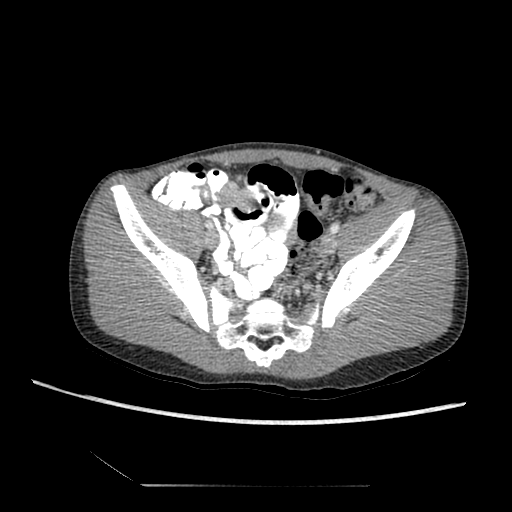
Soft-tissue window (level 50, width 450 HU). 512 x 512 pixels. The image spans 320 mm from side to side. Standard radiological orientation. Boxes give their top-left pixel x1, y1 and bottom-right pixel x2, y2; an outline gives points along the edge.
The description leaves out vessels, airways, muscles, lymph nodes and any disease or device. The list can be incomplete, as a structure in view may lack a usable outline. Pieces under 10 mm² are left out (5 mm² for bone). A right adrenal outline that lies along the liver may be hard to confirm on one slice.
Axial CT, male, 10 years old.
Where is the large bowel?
Outline [305, 168, 324, 168, 338, 174, 362, 177, 378, 193, 379, 198, 373, 205, 360, 210, 346, 209, 342, 199, 328, 206, 322, 220, 326, 229, 315, 243, 317, 251, 327, 258, 289, 296, 284, 296, 272, 286, 288, 266, 288, 249, 299, 242, 295, 226, 299, 212, 307, 206, 300, 185].
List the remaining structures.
- Small bowel: outline [193, 160, 227, 171, 241, 185, 247, 169, 257, 162, 273, 162, 295, 177, 299, 195, 299, 207, 293, 223, 295, 242, 286, 248, 283, 269, 254, 302, 242, 300, 234, 290, 234, 280, 211, 269, 212, 252, 221, 241, 215, 221, 194, 209, 166, 205, 150, 194, 153, 185, 165, 173]
- Bone: outline [114, 185, 125, 187, 141, 218, 159, 239, 193, 262, 207, 301, 209, 331, 198, 326, 184, 303, 176, 296, 168, 280, 128, 237, 111, 189]; outline [212, 286, 234, 304, 227, 313, 227, 320, 233, 324, 247, 313, 246, 309, 254, 302, 271, 299, 283, 307, 282, 313, 292, 324, 308, 326, 307, 322, 317, 305, 317, 318, 310, 325, 313, 333, 309, 347, 300, 352, 287, 349, 268, 366, 258, 365, 248, 359, 240, 347, 229, 349, 223, 347, 216, 336, 218, 327, 212, 319, 212, 303, 209, 296] with a hole [250, 335, 261, 339, 278, 335, 283, 340, 280, 343, 275, 340, 274, 344, 264, 351, 247, 339]; outline [409, 210, 414, 211, 414, 219, 399, 253, 366, 290, 348, 306, 347, 311, 339, 312, 332, 326, 322, 327, 324, 302, 342, 266, 374, 243, 403, 212]
- Body surface (skin): outline [240, 142, 280, 142, 320, 148, 423, 186, 438, 196, 460, 229, 467, 255, 467, 306, 463, 327, 455, 342, 432, 360, 377, 383, 345, 390, 300, 392, 248, 384, 199, 384, 167, 377, 126, 363, 86, 341, 72, 315, 68, 271, 76, 224, 95, 187, 118, 170]